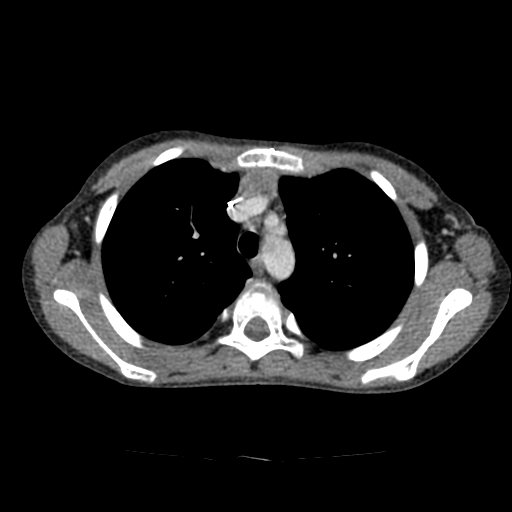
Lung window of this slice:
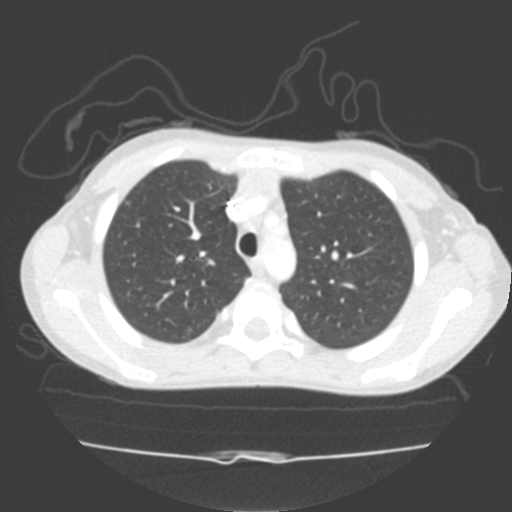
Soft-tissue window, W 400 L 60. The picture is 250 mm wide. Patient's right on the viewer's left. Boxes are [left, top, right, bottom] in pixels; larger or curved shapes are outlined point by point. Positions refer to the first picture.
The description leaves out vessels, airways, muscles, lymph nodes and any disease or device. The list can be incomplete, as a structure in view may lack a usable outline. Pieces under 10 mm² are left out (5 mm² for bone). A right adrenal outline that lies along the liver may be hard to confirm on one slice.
Axial CT image, girl, 8 years old, contrast-enhanced.
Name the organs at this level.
Right lung, vertebral canal, esophagus and left lung.
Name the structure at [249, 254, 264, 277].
Esophagus.
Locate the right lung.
Outline 172,160 202,160 218,172 237,177 237,187 225,203 225,213 237,227 235,251 251,273 213,322 199,336 184,343 158,341 136,330 118,310 102,263 104,238 124,197 150,171 with a hole 190,202 194,205 192,218 200,232 196,240 190,237 191,228 187,222; area 47.0 cm².
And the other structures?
- Vertebral canal: [245, 317, 266, 335]
- Left lung: outline 336,170 358,174 374,184 393,203 407,231 413,253 413,280 396,315 380,333 346,349 329,349 309,337 282,301 278,290 296,268 296,250 288,231 280,181 283,178 310,180; area 44.0 cm²
- Bone: outline 58,289 70,291 75,295 78,300 80,311 89,326 96,335 120,359 128,364 152,372 155,375 155,377 152,380 150,380 148,378 142,379 128,377 123,374 118,364 97,342 78,315 71,308 59,303 54,298 53,294; outline 114,195 116,197 115,208 103,235 98,241 96,240 95,234 96,224 100,211 104,204; outline 103,296 136,334 138,342 137,345 128,343 114,329 102,307 101,298; [154, 148, 181, 164]; outline 246,293 250,296 253,293 258,295 264,294 267,298 272,298 280,314 280,327 283,335 288,339 293,338 297,340 302,346 301,355 295,355 287,349 278,348 252,359 240,349 219,341 232,332 234,327 234,309 238,301 with a hole 255,315 261,316 270,329 270,335 257,342 252,341 243,334 247,321; outline 258,148 277,150 300,158 302,168 293,170 286,168 282,169 274,165 259,166 256,164 253,166 242,166 238,163 239,156 249,150; [286, 314, 298, 333]; outline 396,328 399,329 395,337 378,354 361,361 356,361 352,359 352,353 357,348 367,344; outline 459,288 466,290 471,294 471,302 457,311 446,322 441,333 428,346 419,359 415,372 411,377 401,380 393,374 390,374 371,379 367,382 362,381 362,377 369,370 388,366 401,361 414,353 430,334 439,306 443,299 453,290; [371, 172, 395, 198]; outline 421,244 423,244 425,247 427,254 427,269 423,281 419,284 416,281 415,277 415,250
- Body surface (skin): outline 164,130 194,130 232,137 305,143 360,141 396,152 424,169 490,235 510,262 510,299 484,335 452,366 421,385 398,392 352,394 276,385 148,388 105,377 67,356 41,329 24,293 23,261 37,232 108,155 136,138